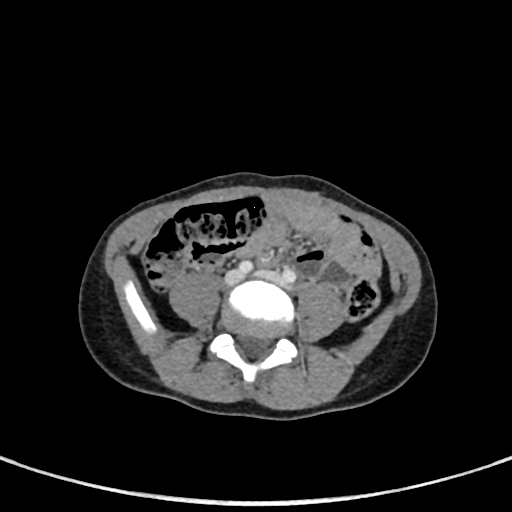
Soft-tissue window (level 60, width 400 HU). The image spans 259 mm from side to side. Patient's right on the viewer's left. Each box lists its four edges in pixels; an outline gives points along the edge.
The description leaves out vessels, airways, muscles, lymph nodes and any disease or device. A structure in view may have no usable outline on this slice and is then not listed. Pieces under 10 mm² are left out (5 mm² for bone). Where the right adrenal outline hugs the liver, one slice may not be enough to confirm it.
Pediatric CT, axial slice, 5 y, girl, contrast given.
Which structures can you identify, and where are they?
| Label | Position |
|---|---|
| Small intestine | outline (264, 194) (335, 210) (360, 222) (377, 242) (382, 263) (379, 279) (376, 281) (360, 273) (342, 290) (337, 290) (300, 276) (288, 259) (315, 241) (299, 232) (258, 255) (242, 260) (229, 256) (223, 266) (216, 269) (187, 269) (190, 246) (194, 241) (206, 244) (248, 241) (259, 234) (272, 216) |
| Large intestine | outline (251, 194) (259, 194) (269, 212) (269, 218) (255, 235) (248, 239) (220, 242) (191, 240) (183, 274) (165, 293) (156, 293) (150, 288) (142, 269) (141, 253) (149, 236) (168, 214) (189, 203) (227, 200); left=344, top=275, right=381, bottom=323 |
| Skeleton | outline (129, 283) (133, 285) (145, 310) (153, 323) (154, 328) (152, 330) (145, 329) (142, 326) (127, 300) (125, 288); outline (222, 334) (227, 334) (231, 337) (233, 347) (240, 358) (247, 364) (253, 366) (258, 366) (261, 364) (274, 351) (277, 344) (282, 339) (289, 341) (294, 346) (296, 352) (295, 355) (286, 363) (281, 363) (267, 368) (258, 368) (253, 378) (248, 381) (245, 379) (243, 372) (237, 366) (218, 356) (211, 349) (211, 345) (214, 339); left=230, top=282, right=293, bottom=321 |
| Outer skin contour | outline (239, 172) (298, 174) (326, 180) (391, 216) (417, 239) (429, 260) (435, 281) (437, 321) (425, 359) (396, 390) (351, 409) (301, 419) (269, 420) (209, 413) (171, 399) (135, 391) (109, 377) (95, 363) (80, 332) (78, 295) (88, 259) (105, 229) (121, 214) (146, 200) (209, 178) |